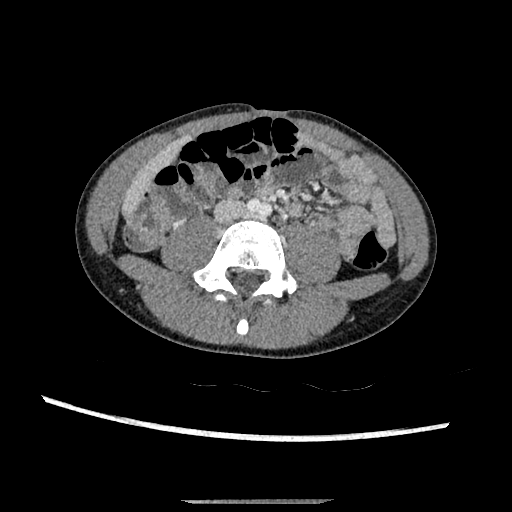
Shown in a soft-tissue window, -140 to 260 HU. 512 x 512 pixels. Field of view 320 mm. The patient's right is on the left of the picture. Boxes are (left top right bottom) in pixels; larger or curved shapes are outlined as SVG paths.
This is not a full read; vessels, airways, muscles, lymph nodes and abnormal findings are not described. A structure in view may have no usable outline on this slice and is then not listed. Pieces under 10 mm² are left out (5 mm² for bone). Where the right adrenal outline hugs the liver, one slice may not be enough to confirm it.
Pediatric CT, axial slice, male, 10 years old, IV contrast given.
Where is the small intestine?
Outline M275 116L288 118L307 135L344 150L347 157L353 152L358 154L370 166L381 182L393 216L394 245L385 246L378 231L369 227L356 238L354 252L346 260L328 235L307 221L289 216L287 207L294 201L303 202L319 212H329L350 203L314 179L280 187L262 198L222 197L241 179L246 169L236 150L252 142L273 147L271 127Z.
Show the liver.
Outline M185 135H189L190 138L183 143L174 155L156 172L146 186L133 209L129 213L125 214L122 211V202L132 180L137 173L149 160L166 146Z.
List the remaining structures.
- Large intestine: outline M263 115L271 116L272 146L253 140L236 148L233 152L243 162L244 170L211 207L172 229L152 251L135 253L125 246L121 238L124 217L134 211L153 178L185 143L200 132Z; (350 229 388 271)
- Bones: outline M247 220L267 225L280 237L285 262L281 278L286 281L289 274L294 279L296 287L291 293L286 288L280 297L272 294L253 295L261 284L270 278V272L267 269H247L238 265L228 266L225 271L226 279L236 292L234 294L220 288L208 291L195 280L194 273L209 263L223 233L233 224Z; (216 294 225 300); (237 319 248 334)
- Skin surface: outline M229 103L275 113L316 112L333 118L383 150L417 187L433 219L435 259L419 296L387 327L351 345L305 357L278 359L218 353L180 345L149 331L114 307L92 283L78 254L75 231L78 204L92 175L111 154L142 132L195 110Z